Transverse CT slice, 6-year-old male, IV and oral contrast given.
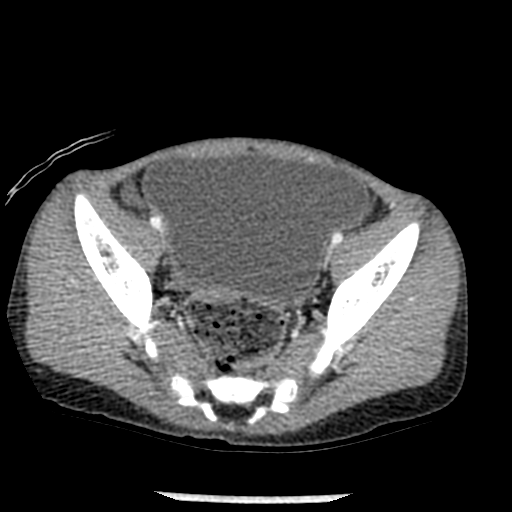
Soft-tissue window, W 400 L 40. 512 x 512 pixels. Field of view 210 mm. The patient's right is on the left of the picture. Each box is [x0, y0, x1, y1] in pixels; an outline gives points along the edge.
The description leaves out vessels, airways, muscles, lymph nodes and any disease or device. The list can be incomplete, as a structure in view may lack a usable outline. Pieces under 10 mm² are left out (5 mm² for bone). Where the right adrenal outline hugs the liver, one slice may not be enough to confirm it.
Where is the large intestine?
At [120, 179, 142, 207]; outline 193,291 241,296 282,312 287,318 286,330 275,358 242,373 226,374 213,369 196,346 184,320 183,303; 11.9 cm².
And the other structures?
- Urinary bladder: outline 231,151 255,151 339,166 358,176 367,190 365,214 328,241 313,287 297,301 283,304 235,291 185,287 174,274 164,229 144,197 144,174 148,166 160,158; 42.7 cm²
- Bones: outline 78,195 82,195 89,202 110,233 148,277 152,301 143,325 136,325 120,311 89,264 76,227 75,201; [146, 339, 156, 357]; outline 177,375 187,381 193,393 193,398 199,405 205,403 209,405 211,411 215,416 214,420 211,420 207,417 203,409 198,404 184,405 179,402 181,396 172,387 172,379; [207, 377, 267, 402]; [249, 408, 264, 422]; [271, 379, 297, 412]; outline 412,223 418,227 417,241 400,279 367,321 333,351 323,370 314,372 310,366 326,341 328,311 335,291 344,280
- Skin surface: outline 216,136 280,138 327,150 422,196 441,212 461,249 467,282 467,364 461,386 449,403 429,415 341,441 302,447 261,448 174,437 81,413 53,402 38,388 16,344 7,303 24,236 46,194 59,179 74,170 112,166 171,144